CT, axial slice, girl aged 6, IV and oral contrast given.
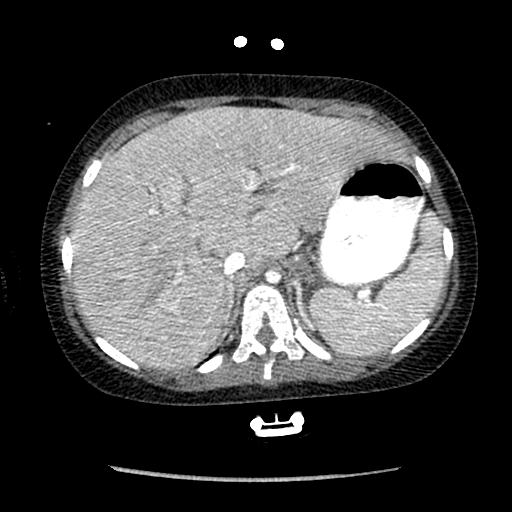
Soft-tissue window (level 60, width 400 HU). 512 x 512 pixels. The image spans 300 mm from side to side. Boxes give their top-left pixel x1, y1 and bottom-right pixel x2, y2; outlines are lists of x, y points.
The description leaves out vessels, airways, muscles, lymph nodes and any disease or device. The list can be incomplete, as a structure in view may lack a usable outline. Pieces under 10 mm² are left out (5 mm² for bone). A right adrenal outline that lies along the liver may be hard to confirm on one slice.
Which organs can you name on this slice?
Spinal canal, liver, spleen, stomach, right adrenal gland and left adrenal gland.
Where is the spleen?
Outline [427, 210, 436, 214, 442, 226, 445, 265, 443, 283, 430, 309, 407, 333, 384, 349, 349, 353, 332, 347, 311, 315, 313, 294, 323, 288, 338, 288, 360, 300, 372, 300, 384, 283, 405, 266, 418, 243, 420, 225]; about 29.7 cm² on this slice.
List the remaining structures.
- Spinal canal: x1=258 y1=327 x2=274 y2=344
- Liver: outline [234, 106, 290, 110, 367, 124, 396, 141, 410, 162, 369, 158, 353, 165, 331, 191, 321, 223, 315, 231, 304, 232, 282, 258, 254, 266, 226, 287, 223, 322, 201, 358, 178, 366, 143, 363, 103, 338, 80, 302, 75, 281, 74, 240, 82, 206, 105, 163, 130, 140, 182, 114]; about 170.9 cm² on this slice
- Stomach: outline [374, 161, 404, 164, 419, 179, 424, 196, 417, 227, 400, 269, 370, 284, 337, 283, 322, 271, 317, 257, 326, 211, 346, 176]; about 34.8 cm² on this slice
- Right adrenal gland: x1=226 y1=285 x2=234 y2=318
- Left adrenal gland: outline [298, 282, 301, 286, 302, 292, 302, 309, 314, 325, 315, 329, 313, 331, 311, 331, 304, 323, 298, 313, 296, 290, 296, 284]; about 1.1 cm² on this slice
- Skeleton: outline [66, 238, 69, 238, 70, 243, 73, 246, 72, 262, 69, 267, 69, 271, 64, 267, 62, 261, 62, 245]; x1=83 y1=160 x2=101 y2=185; outline [97, 338, 105, 340, 110, 345, 127, 356, 137, 365, 137, 367, 134, 368, 126, 365, 106, 353, 98, 344, 96, 340]; x1=199 y1=356 x2=221 y2=372; outline [257, 286, 272, 288, 279, 293, 286, 307, 292, 329, 295, 331, 299, 327, 314, 343, 329, 354, 327, 359, 314, 355, 296, 338, 295, 341, 303, 351, 300, 358, 291, 359, 283, 350, 272, 350, 271, 345, 280, 337, 282, 331, 279, 327, 272, 325, 268, 319, 253, 331, 254, 337, 265, 350, 262, 353, 252, 351, 243, 361, 233, 359, 234, 350, 242, 336, 244, 303, 250, 292]; x1=264 y1=364 x2=271 y2=379; outline [423, 319, 428, 320, 428, 323, 424, 330, 413, 341, 402, 349, 396, 352, 392, 351, 399, 341]; x1=416 y1=157 x2=430 y2=182; x1=443 y1=228 x2=453 y2=260
- Outer skin contour: x1=1 y1=269 x2=6 y2=300; outline [210, 72, 303, 74, 362, 80, 397, 97, 423, 123, 461, 184, 475, 225, 478, 254, 477, 286, 469, 322, 455, 350, 433, 373, 409, 385, 369, 393, 304, 398, 295, 402, 188, 406, 146, 403, 110, 395, 87, 382, 67, 360, 50, 325, 40, 278, 42, 227, 58, 176, 83, 135, 122, 96, 161, 78]